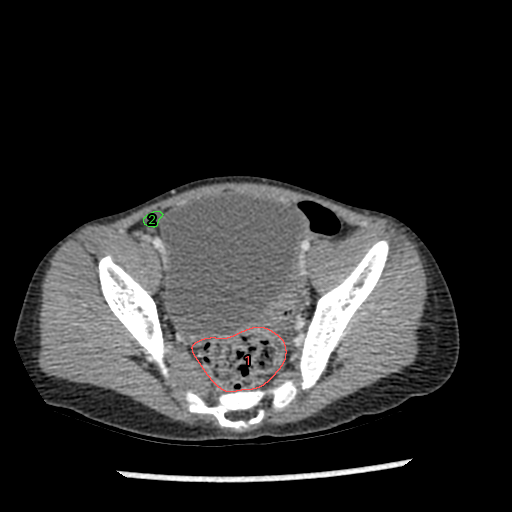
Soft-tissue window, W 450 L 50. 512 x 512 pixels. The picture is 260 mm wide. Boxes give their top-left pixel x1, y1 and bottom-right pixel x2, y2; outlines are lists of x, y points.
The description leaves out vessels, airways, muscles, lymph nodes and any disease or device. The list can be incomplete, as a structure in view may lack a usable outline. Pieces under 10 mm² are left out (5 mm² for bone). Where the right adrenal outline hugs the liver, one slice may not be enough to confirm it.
Axial CT image, female aged 7, with intravenous and oral contrast.
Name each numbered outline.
1: rectum
2: small bowel
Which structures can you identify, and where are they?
Small bowel: x1=143 y1=211 x2=163 y2=227
Large bowel: outline [291, 282, 295, 285, 300, 300, 300, 306, 297, 316, 290, 323, 284, 326, 270, 326, 259, 324, 257, 322, 258, 320, 265, 315, 276, 302, 286, 293]; x1=295 y1=199 x2=342 y2=238
Bladder: outline [234, 192, 283, 202, 298, 213, 302, 233, 289, 275, 275, 298, 238, 330, 229, 334, 186, 336, 175, 327, 167, 311, 167, 252, 160, 234, 160, 221, 169, 211, 184, 203]
Rectum: outline [252, 327, 264, 327, 277, 334, 285, 345, 285, 359, 275, 374, 263, 385, 252, 389, 225, 391, 206, 374, 191, 347, 204, 338, 226, 338]
Bone: outline [106, 256, 109, 256, 117, 266, 145, 290, 154, 302, 163, 340, 160, 362, 147, 352, 111, 310, 103, 294, 99, 276, 99, 263]; outline [248, 391, 259, 391, 263, 394, 257, 402, 250, 407, 229, 409, 223, 414, 223, 416, 227, 420, 231, 422, 242, 421, 246, 424, 245, 426, 241, 425, 238, 428, 223, 426, 213, 414, 193, 412, 189, 409, 191, 403, 187, 399, 187, 394, 189, 392, 196, 395, 208, 408, 213, 408, 217, 407, 221, 403, 220, 398, 225, 394]; x1=249 y1=410 x2=263 y2=424; x1=273 y1=381 x2=295 y2=408; outline [379, 241, 384, 241, 388, 250, 376, 284, 350, 318, 343, 330, 345, 333, 330, 352, 315, 382, 303, 388, 300, 367, 302, 351, 318, 301, 349, 276]
Body surface (skin): outline [222, 176, 254, 176, 284, 182, 327, 202, 386, 214, 414, 232, 439, 267, 455, 310, 458, 354, 448, 379, 431, 393, 331, 429, 298, 436, 247, 440, 175, 441, 147, 437, 105, 425, 49, 402, 33, 381, 16, 340, 16, 327, 26, 292, 44, 256, 64, 237, 92, 220, 127, 210, 184, 184]